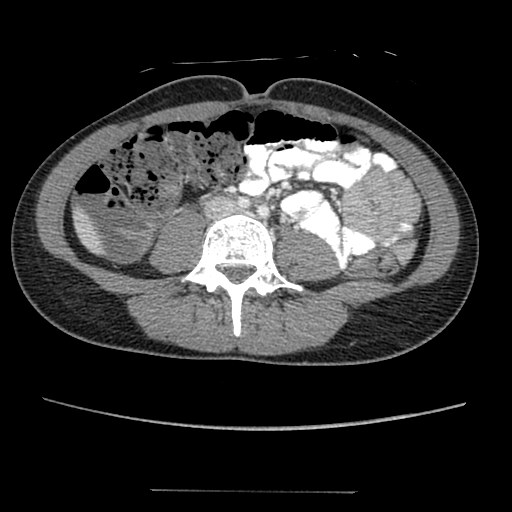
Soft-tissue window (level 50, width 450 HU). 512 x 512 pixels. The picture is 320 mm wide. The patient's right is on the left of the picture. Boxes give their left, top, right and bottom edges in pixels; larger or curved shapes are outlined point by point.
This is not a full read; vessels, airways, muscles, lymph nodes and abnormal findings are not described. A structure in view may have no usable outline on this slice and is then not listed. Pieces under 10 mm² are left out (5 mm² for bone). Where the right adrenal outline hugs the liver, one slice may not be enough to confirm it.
Transverse CT slice, girl, 16 years old, with intravenous and oral contrast.
Anatomy:
| Structure | Location |
|---|---|
| Liver | outline (74, 201) (80, 204) (97, 231) (104, 249) (104, 252) (102, 254) (100, 255) (90, 251) (78, 237) (74, 226) (72, 214) |
| Large intestine | outline (230, 108) (246, 108) (255, 114) (242, 148) (247, 158) (243, 177) (236, 183) (217, 189) (185, 183) (174, 212) (161, 225) (140, 259) (125, 264) (109, 261) (105, 257) (104, 241) (90, 215) (84, 205) (72, 196) (73, 186) (83, 170) (105, 150) (150, 124) (179, 119) (209, 119); outline (343, 131) (356, 133) (360, 139) (359, 144) (353, 149) (340, 148) (339, 134); outline (374, 248) (384, 248) (392, 253) (397, 261) (399, 270) (394, 274) (386, 276) (344, 277) (343, 275) (345, 271) (353, 262) (366, 252) |
| Small intestine | outline (260, 110) (275, 110) (330, 123) (337, 130) (337, 143) (341, 150) (353, 151) (362, 146) (372, 152) (381, 152) (404, 172) (419, 192) (424, 208) (415, 233) (417, 244) (405, 265) (400, 263) (393, 250) (380, 244) (368, 247) (341, 269) (325, 240) (301, 228) (280, 209) (281, 201) (288, 195) (316, 190) (327, 199) (337, 215) (343, 190) (333, 183) (321, 182) (300, 173) (275, 181) (255, 196) (238, 189) (248, 170) (249, 157) (245, 148) (254, 133) |
| Skeleton | outline (239, 214) (264, 224) (272, 239) (272, 259) (278, 273) (288, 282) (300, 286) (301, 290) (280, 286) (262, 295) (254, 287) (249, 287) (242, 296) (240, 333) (237, 336) (233, 332) (231, 298) (227, 290) (219, 285) (213, 291) (208, 291) (204, 284) (183, 279) (200, 260) (206, 234) (212, 225) (222, 218) with a hole (239, 263) (251, 264) (257, 268) (240, 284) (232, 283) (215, 268) (216, 264) |
| Outer skin contour | outline (194, 74) (227, 76) (252, 91) (264, 90) (290, 78) (330, 82) (365, 98) (428, 144) (462, 184) (473, 208) (479, 238) (477, 268) (471, 289) (451, 321) (425, 343) (390, 359) (355, 365) (279, 365) (238, 359) (180, 359) (101, 347) (69, 335) (43, 317) (22, 291) (11, 256) (14, 214) (30, 178) (52, 152) (87, 125) (161, 84) |